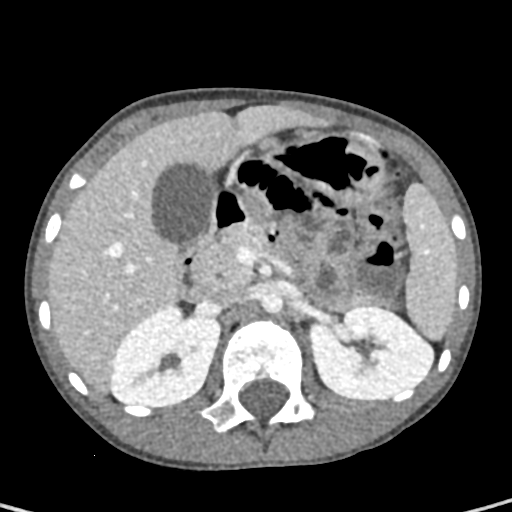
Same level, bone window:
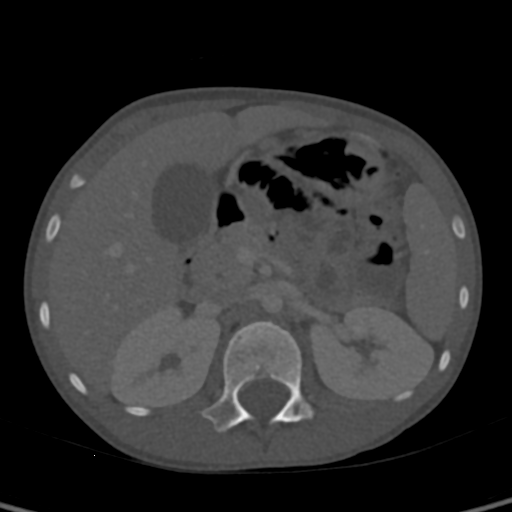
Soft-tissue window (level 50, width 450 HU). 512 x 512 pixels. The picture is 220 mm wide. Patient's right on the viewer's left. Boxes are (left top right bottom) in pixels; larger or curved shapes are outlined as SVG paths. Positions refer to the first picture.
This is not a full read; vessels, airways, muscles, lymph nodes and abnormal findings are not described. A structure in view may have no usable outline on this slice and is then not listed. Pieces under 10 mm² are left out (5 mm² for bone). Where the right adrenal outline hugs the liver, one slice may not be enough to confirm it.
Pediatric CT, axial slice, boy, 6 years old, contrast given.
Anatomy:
Liver: outline M261 105L291 108L329 123L270 131L215 169L196 159L178 158L157 172L149 191L148 217L154 234L178 251L175 270L177 299L142 319L123 336L113 357L108 391H100L72 366L64 354L50 307V264L72 204L118 151L148 130L195 114L219 112L234 116L247 108Z. The right kidney is at outline M169 306L179 308L185 319L207 317L219 324V339L205 379L197 391L174 403L162 406L123 403L114 397L111 390L118 349L134 328Z. Gallbladder: outline M177 160L199 162L208 169L214 182L213 207L205 230L195 240L182 245H175L160 238L150 217V196L154 180L163 167Z. The duodenum is at outline M221 188H231L235 191L248 220L242 225L236 226L205 243L197 250L195 270L202 286L196 298L186 301L180 297L178 292V268L184 252L207 232L214 210L216 194Z. Pancreas: outline M248 225H256L260 228V245L255 248L241 244L237 247L235 257L240 264L253 271L251 280L245 285L229 288H217L208 285L202 279L197 268L198 252L206 245L236 228Z; (332 297 385 310). Small intestine: outline M247 158L269 161L303 186L329 196L350 211L355 223V244L349 261V297L327 308L320 306L294 281L293 270L264 250L262 225L271 213L268 201L261 194L240 186L235 179L236 166Z. Spinal canal at (240 381 285 415). The stomach is at (241 190 268 221); outline M324 133L347 136L368 148L381 160L385 167L386 181L375 200L359 206L345 203L286 171L266 154L286 142Z. The left kidney is at outline M360 307H376L393 313L431 346L433 361L420 382L386 399H358L340 395L322 381L310 340L313 324L329 328L365 363L370 360L371 351L385 347L370 340H356L349 334L344 316Z. Large intestine: outline M393 169L402 173L394 182L396 189L393 193L400 207L403 234V242L396 249L395 255L406 270L397 295L403 306L400 311L390 309L387 302L381 298L356 295L351 275L352 261L362 240L356 209L381 197L388 173Z; (375 146 391 160). Spleen: outline M412 183L422 184L428 190L443 216L454 246L455 292L452 311L443 334L436 341L424 336L414 326L406 308V281L411 253L402 208L406 190Z. Bones: (39 301 50 328); (45 213 61 242); (69 373 87 394); (70 174 85 188); (125 405 150 416); outline M255 321H270L286 330L294 339L301 357L300 392L313 415L296 422L270 423L289 399L290 391L283 383L266 374L247 381L237 393L238 401L253 418L225 431H217L213 422L201 412L213 405L223 392V358L228 342L239 329Z; (394 389 413 401); (438 350 450 371); (451 216 465 239); (458 286 469 309). Skin surface at outline M205 87L306 92L352 102L384 114L406 126L431 147L454 177L468 204L481 260L480 306L469 350L455 380L438 403L381 445L350 457L312 465L221 473L167 469L140 461L101 437L65 401L42 365L28 326L24 276L34 224L54 179L76 151L124 107L163 92Z.